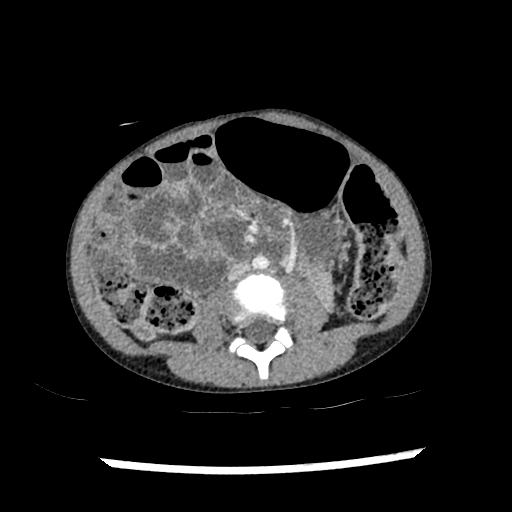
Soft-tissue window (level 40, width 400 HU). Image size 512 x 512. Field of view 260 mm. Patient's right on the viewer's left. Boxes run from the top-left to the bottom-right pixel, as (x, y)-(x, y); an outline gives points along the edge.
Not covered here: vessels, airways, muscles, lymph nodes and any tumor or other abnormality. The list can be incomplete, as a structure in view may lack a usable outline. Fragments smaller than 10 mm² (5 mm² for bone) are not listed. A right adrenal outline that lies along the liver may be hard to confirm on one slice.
Pediatric CT, axial slice, girl aged 5, IV contrast given.
On this slice:
[{"structure": "small intestine", "location": ["outline (205, 132) (211, 136) (213, 150) (221, 166) (244, 187) (284, 211) (282, 226) (290, 229) (291, 241) (284, 267) (271, 267) (271, 260) (261, 251) (254, 258) (232, 264) (223, 285) (197, 296) (178, 283) (135, 277) (115, 247) (118, 226) (111, 221) (96, 227) (96, 217) (101, 212) (113, 219) (123, 219) (129, 210) (129, 189) (154, 190) (165, 181) (163, 166) (153, 154) (154, 150) with a hole (233, 203) (261, 225) (258, 242) (252, 248) (244, 245) (244, 235) (250, 222) (237, 219) (229, 208)", "(132, 325)-(157, 341)", "outline (325, 210) (332, 215) (340, 232) (339, 243) (332, 263) (335, 302) (332, 312) (326, 309) (311, 282) (294, 270) (298, 249) (292, 217) (311, 216)"]},
{"structure": "large intestine", "location": ["outline (108, 224) (113, 224) (117, 230) (113, 247) (133, 278) (171, 283) (185, 289) (195, 298) (198, 319) (190, 329) (168, 333) (157, 331) (146, 323) (120, 327) (108, 315) (94, 289) (87, 260) (87, 253) (96, 245) (102, 229)", "outline (141, 154) (147, 154) (159, 162) (162, 170) (162, 183) (151, 188) (129, 186) (126, 189) (127, 209) (125, 215) (122, 217) (113, 217) (106, 214) (102, 210) (102, 200) (108, 186) (123, 167)", "outline (239, 116) (256, 116) (326, 134) (344, 145) (350, 164) (358, 160) (373, 169) (399, 214) (406, 255) (403, 283) (383, 314) (360, 320) (347, 308) (358, 240) (341, 205) (339, 190) (324, 208) (308, 214) (295, 213) (246, 186) (223, 165) (216, 152) (214, 132) (224, 122)"]},
{"structure": "skeleton", "location": ["outline (281, 329) (284, 329) (288, 333) (291, 343) (282, 352) (274, 356) (270, 360) (267, 367) (267, 375) (264, 378) (260, 376) (257, 366) (250, 359) (238, 354) (230, 348) (232, 343) (236, 339) (241, 339) (255, 350) (263, 351) (267, 349) (274, 341) (276, 334)", "(234, 277)-(284, 319)"]},
{"structure": "outer skin contour", "location": ["outline (266, 109) (294, 112) (316, 120) (367, 150) (402, 182) (422, 219) (430, 250) (429, 290) (419, 317) (406, 335) (378, 358) (335, 379) (304, 387) (207, 393) (165, 385) (127, 369) (91, 339) (70, 299) (65, 268) (66, 248) (80, 205) (105, 173) (163, 134) (195, 121)"]}]